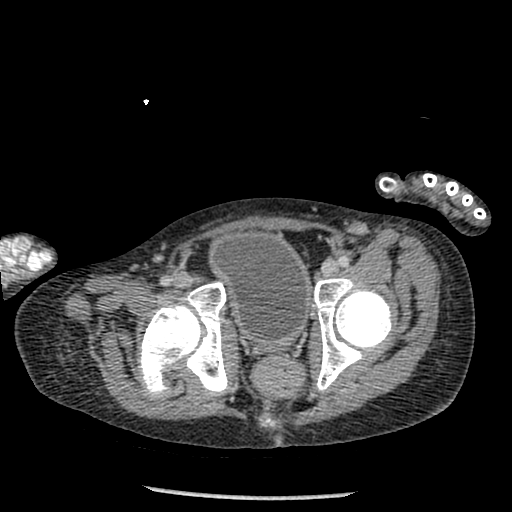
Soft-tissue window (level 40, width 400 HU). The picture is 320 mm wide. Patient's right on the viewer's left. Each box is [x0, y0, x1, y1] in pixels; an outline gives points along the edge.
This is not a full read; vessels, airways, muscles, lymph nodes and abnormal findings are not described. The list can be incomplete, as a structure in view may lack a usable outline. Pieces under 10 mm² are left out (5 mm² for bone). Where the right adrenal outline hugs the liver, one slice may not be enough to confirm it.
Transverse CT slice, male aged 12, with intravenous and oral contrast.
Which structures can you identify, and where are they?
| Label | Position |
|---|---|
| Urinary bladder | outline 239,231 275,234 295,249 306,268 312,290 311,308 301,333 288,346 264,347 242,334 234,320 227,286 210,267 208,251 213,239 |
| Rectum | outline 274,353 282,354 298,361 305,369 303,387 301,391 293,397 286,399 268,397 262,394 251,380 251,372 254,365 260,359 |
| Right femoral head | outline 166,306 182,306 190,311 199,324 200,335 197,344 191,351 163,367 161,371 163,391 152,391 146,386 143,378 142,343 151,319 160,308 |
| Left femoral head | outline 357,292 375,294 389,308 389,331 384,338 373,345 358,345 347,340 340,333 337,326 336,315 340,304 346,297 |
| Other bones | outline 17,236 25,236 29,240 29,248 25,252 19,251 14,260 14,263 10,264 8,262 1,262 1,241 7,240 11,243; outline 32,252 38,255 40,253 47,254 49,256 49,259 43,259 41,261 40,267 36,269 31,269 27,264 28,258; outline 216,282 222,284 226,296 224,304 217,314 223,368 227,380 227,385 220,391 213,391 205,387 199,377 187,365 188,358 201,345 202,339 207,335 201,316 187,298 191,292 201,286; outline 340,278 350,281 352,285 333,306 332,327 334,335 338,341 358,351 361,357 346,366 327,387 320,389 317,385 317,379 322,364 322,338 318,315 320,309 314,300 314,290 320,280; [380, 178, 397, 191]; [423, 174, 436, 187]; [446, 182, 458, 195]; [462, 194, 472, 206]; [473, 208, 485, 219] |
| Skin surface | outline 267,197 306,199 365,212 402,214 449,233 469,275 475,334 465,378 444,409 405,429 350,443 222,450 169,443 114,427 52,400 37,387 16,342 17,300 1,290 1,236 12,233 37,236 53,249 61,269 71,269 122,254 172,222 198,210 234,200; outline 418,171 442,174 473,192 489,213 489,222 485,229 471,235 457,233 435,212 424,207 391,201 378,189 378,179 384,174 409,174 |